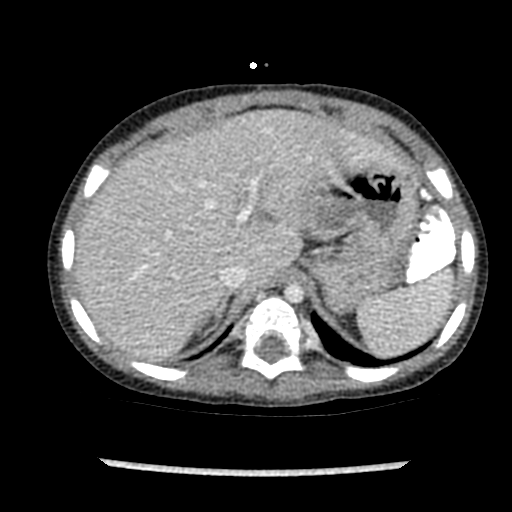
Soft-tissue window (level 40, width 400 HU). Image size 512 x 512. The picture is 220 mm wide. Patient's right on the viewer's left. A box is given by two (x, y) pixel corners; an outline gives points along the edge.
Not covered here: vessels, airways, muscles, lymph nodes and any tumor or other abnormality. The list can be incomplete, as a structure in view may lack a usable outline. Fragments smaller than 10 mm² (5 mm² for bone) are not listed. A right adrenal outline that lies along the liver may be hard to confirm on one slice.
Axial CT, 2 y, male, with intravenous and oral contrast.
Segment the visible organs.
Liver: outline (261, 110) (290, 111) (343, 126) (388, 149) (402, 162) (349, 157) (319, 169) (309, 178) (303, 192) (299, 211) (302, 245) (294, 258) (236, 284) (201, 316) (168, 355) (145, 357) (116, 346) (97, 327) (80, 294) (76, 250) (80, 230) (92, 204) (117, 169) (136, 154) (235, 116). Right adrenal: outline (228, 297) (217, 327) (209, 334) (200, 337) (207, 329) (216, 322) (217, 309) (220, 303). Vertebral canal at (258, 330)-(286, 362). Stomach at outline (355, 160) (409, 168) (416, 181) (416, 213) (398, 282) (365, 296) (348, 311) (337, 312) (324, 297) (316, 275) (305, 259) (305, 207) (308, 193) (320, 175). Spleen at outline (447, 269) (453, 272) (453, 286) (443, 316) (432, 334) (421, 343) (393, 355) (372, 352) (358, 320) (360, 304) (371, 295) (405, 289). Large bowel: outline (421, 185) (427, 185) (453, 224) (455, 258) (450, 265) (439, 271) (406, 284) (407, 267) (421, 206) (419, 191). Bone: (62, 230)-(74, 268); (71, 299)-(99, 341); (84, 165)-(108, 196); outline (133, 362) (147, 363) (163, 368) (174, 369) (185, 373) (182, 377) (174, 380) (160, 379) (140, 371) (132, 365); outline (270, 298) (282, 300) (293, 310) (297, 320) (296, 326) (300, 334) (295, 355) (301, 366) (301, 369) (285, 370) (271, 378) (256, 369) (242, 364) (246, 353) (246, 327) (252, 322) (250, 316) (260, 303) with a hole (269, 329) (281, 332) (292, 351) (289, 357) (271, 365) (257, 357) (252, 350) (259, 337); (347, 367)-(397, 382); (427, 168)-(452, 198); (437, 303)-(465, 346); (461, 231)-(474, 272). The body surface (skin) is at outline (247, 82) (330, 84) (381, 96) (409, 112) (426, 128) (462, 180) (476, 208) (485, 237) (488, 258) (485, 295) (476, 325) (463, 349) (445, 368) (422, 384) (391, 395) (300, 408) (190, 403) (145, 395) (117, 384) (89, 363) (64, 332) (50, 294) (47, 249) (60, 202) (85, 158) (115, 125) (155, 100) (191, 88).